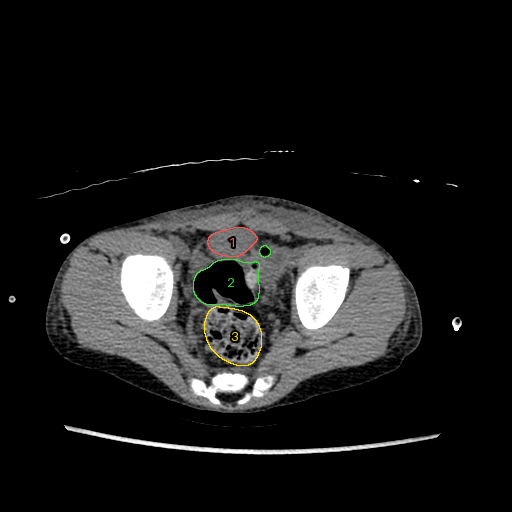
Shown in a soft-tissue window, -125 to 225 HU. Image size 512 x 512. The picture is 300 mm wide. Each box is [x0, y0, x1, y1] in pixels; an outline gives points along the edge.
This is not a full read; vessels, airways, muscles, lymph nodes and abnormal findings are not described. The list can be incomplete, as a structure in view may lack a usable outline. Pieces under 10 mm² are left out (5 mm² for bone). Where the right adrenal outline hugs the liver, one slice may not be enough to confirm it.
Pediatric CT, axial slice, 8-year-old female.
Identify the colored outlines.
1: bladder
2: large bowel
3: rectum
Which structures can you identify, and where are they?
Large bowel: outline 221,259 236,259 243,262 256,261 259,263 259,293 254,303 243,306 205,304 196,297 193,291 193,280 196,273; [259, 245, 270, 257]
Rectum: outline 215,306 242,310 250,314 258,323 261,331 261,347 252,363 248,365 230,363 219,357 210,348 204,333 204,321 208,311
Bladder: [207, 227, 257, 256]
Bone: outline 138,254 162,258 172,273 173,282 169,303 163,314 157,319 148,320 139,316 122,291 121,272 124,261 129,256; outline 224,373 239,374 242,375 246,380 240,388 235,390 224,390 218,387 215,390 214,397 219,403 216,404 206,396 198,394 192,387 192,382 194,380 199,380 207,389 213,388 215,386 213,379 219,374 220,375; [253, 376, 270, 396]; outline 331,265 348,269 348,281 344,298 326,323 318,328 307,328 302,323 297,311 296,285 309,268
Body surface (skin): outline 244,194 282,198 318,210 358,230 389,253 411,283 421,312 419,341 392,371 360,385 258,413 213,413 169,401 101,371 77,365 54,348 46,331 46,308 58,271 68,251 77,242 111,226